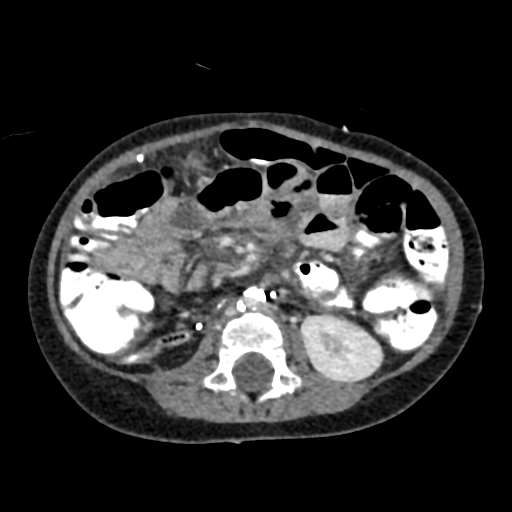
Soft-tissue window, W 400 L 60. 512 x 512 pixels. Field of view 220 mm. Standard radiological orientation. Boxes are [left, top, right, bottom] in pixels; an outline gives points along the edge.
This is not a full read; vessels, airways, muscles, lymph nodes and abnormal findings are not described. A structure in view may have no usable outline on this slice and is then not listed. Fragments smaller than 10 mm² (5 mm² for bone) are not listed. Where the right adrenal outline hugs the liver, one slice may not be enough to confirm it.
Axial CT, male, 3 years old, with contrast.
Anatomy:
Gallbladder: [188, 150, 206, 168]. Small bowel at outline 349,156 382,164 412,183 405,199 397,248 389,261 357,290 355,306 350,310 312,309 281,270 289,262 308,258 317,258 335,268 339,264 336,253 293,240 264,244 248,231 238,228 223,227 185,241 184,271 199,261 209,265 206,282 197,289 175,294 163,287 154,287 104,269 96,262 103,251 134,236 141,221 168,195 177,191 187,192 198,177 222,166 247,164 261,167 292,161 317,174 332,166 346,164; [209, 296, 233, 315]. Large bowel: outline 165,163 172,164 177,170 173,188 140,219 133,234 101,251 95,258 95,264 101,270 138,282 155,300 154,311 140,321 134,350 177,330 191,332 191,338 163,349 141,363 119,365 81,343 68,326 58,294 62,252 78,209 92,189 115,178; outline 235,126 260,126 276,130 319,146 339,150 347,156 347,160 344,163 329,165 317,172 310,171 297,161 287,159 262,165 239,161 223,152 217,141 217,135 220,132; outline 415,186 431,199 443,223 448,243 448,270 429,336 417,349 399,352 377,334 362,309 361,297 366,287 391,270 410,269 401,244 406,202. Left kidney at outline 324,313 346,319 375,338 383,352 383,359 368,377 358,381 337,381 324,376 314,367 306,352 301,325 306,317. The bone is at outline 250,312 267,316 277,325 281,334 280,347 285,355 285,364 300,380 300,384 291,392 260,399 272,389 275,370 272,363 257,351 247,351 235,360 231,369 235,384 233,389 215,390 204,384 204,379 212,374 219,364 220,349 227,347 222,342 223,331 227,324. The body surface (skin) is at outline 197,113 288,113 365,132 413,154 438,172 459,194 475,222 481,241 484,263 481,308 455,361 422,397 404,411 376,425 331,436 237,443 171,443 127,435 103,425 86,413 60,384 38,345 28,307 31,256 49,212 80,170 108,145 148,124.